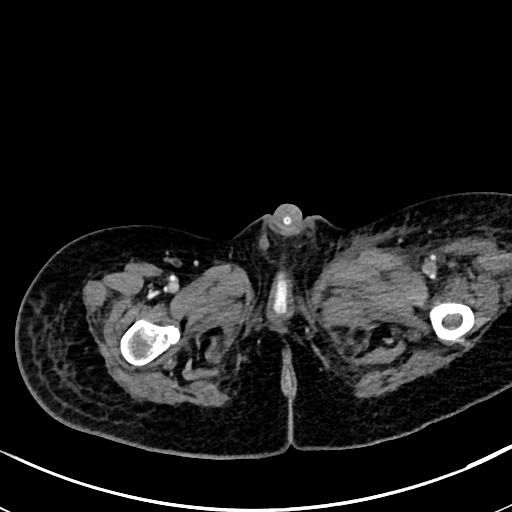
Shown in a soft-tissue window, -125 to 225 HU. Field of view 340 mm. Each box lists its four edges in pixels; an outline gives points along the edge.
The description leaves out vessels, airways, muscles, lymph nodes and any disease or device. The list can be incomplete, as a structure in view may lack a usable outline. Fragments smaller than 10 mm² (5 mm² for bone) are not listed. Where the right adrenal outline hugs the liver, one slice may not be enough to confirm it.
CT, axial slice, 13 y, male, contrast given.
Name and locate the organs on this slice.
[{"structure": "upper right femur", "location": ["left=121, top=321, right=179, bottom=365"]},
{"structure": "upper left femur", "location": ["left=430, top=304, right=473, bottom=339"]},
{"structure": "body surface (skin)", "location": ["outline (460, 192) (503, 192) (511, 195) (511, 388) (416, 433) (358, 449) (292, 450) (267, 459) (174, 457) (143, 451) (66, 427) (38, 404) (22, 378) (16, 359) (14, 331) (24, 295) (49, 259) (66, 244) (85, 234) (115, 226) (149, 224) (223, 239) (285, 205) (339, 226) (353, 228) (417, 202)"]}]